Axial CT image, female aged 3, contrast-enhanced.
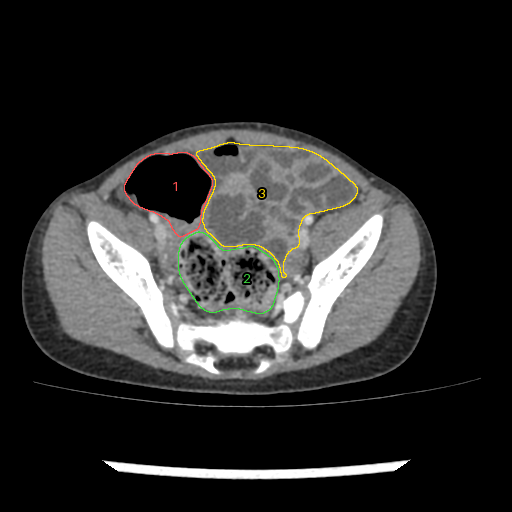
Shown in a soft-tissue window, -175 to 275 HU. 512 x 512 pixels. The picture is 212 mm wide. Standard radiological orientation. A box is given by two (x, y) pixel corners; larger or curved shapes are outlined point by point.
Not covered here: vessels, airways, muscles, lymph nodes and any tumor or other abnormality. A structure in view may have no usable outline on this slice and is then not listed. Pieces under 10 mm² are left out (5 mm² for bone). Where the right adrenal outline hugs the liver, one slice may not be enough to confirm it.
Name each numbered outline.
1: large intestine
2: rectum
3: small intestine
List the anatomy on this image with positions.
Large intestine: outline (177, 152) (193, 155) (212, 179) (198, 228) (180, 237) (166, 219) (134, 204) (124, 191) (127, 178) (143, 158) (154, 153)
Rectum: outline (198, 231) (208, 235) (223, 250) (254, 246) (274, 260) (279, 281) (269, 310) (255, 313) (229, 308) (209, 312) (198, 305) (178, 270) (180, 244)
Small intestine: outline (227, 142) (289, 146) (312, 151) (357, 187) (357, 193) (349, 203) (310, 213) (302, 219) (298, 230) (299, 244) (288, 252) (283, 262) (285, 277) (281, 276) (278, 262) (262, 247) (254, 244) (223, 246) (204, 228) (203, 212) (215, 180) (196, 152)
Gonad (ovary): (285, 250)-(307, 275)
Bones: outline (91, 222) (104, 227) (146, 259) (153, 279) (161, 292) (163, 308) (171, 325) (173, 344) (170, 347) (158, 341) (141, 308) (99, 264) (88, 238) (88, 225); outline (377, 214) (381, 217) (381, 230) (375, 248) (333, 302) (319, 341) (314, 346) (307, 347) (298, 338) (303, 310) (286, 325) (291, 332) (291, 342) (281, 352) (268, 343) (242, 353) (224, 352) (201, 338) (193, 341) (191, 349) (183, 349) (179, 345) (176, 338) (181, 324) (217, 326) (237, 320) (267, 328) (284, 324) (284, 300) (299, 292) (305, 309) (311, 297) (308, 284) (315, 267); (187, 354)-(217, 373); (256, 360)-(270, 373)
Skin surface: outline (235, 122) (274, 124) (316, 137) (390, 183) (412, 203) (431, 238) (436, 283) (425, 326) (410, 354) (395, 368) (369, 380) (274, 396) (202, 395) (131, 386) (83, 375) (48, 356) (30, 333) (22, 305) (26, 249) (46, 209) (70, 188) (174, 132) (204, 124)